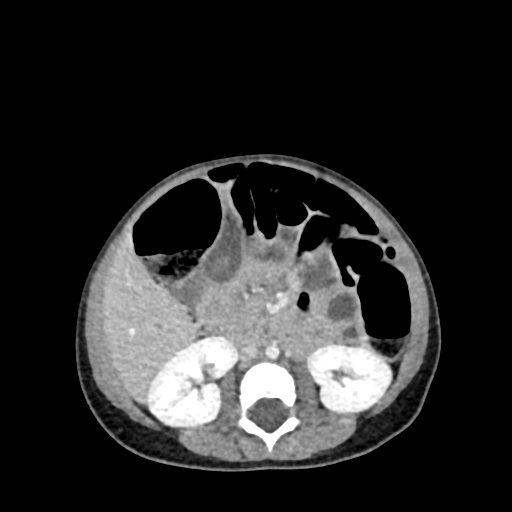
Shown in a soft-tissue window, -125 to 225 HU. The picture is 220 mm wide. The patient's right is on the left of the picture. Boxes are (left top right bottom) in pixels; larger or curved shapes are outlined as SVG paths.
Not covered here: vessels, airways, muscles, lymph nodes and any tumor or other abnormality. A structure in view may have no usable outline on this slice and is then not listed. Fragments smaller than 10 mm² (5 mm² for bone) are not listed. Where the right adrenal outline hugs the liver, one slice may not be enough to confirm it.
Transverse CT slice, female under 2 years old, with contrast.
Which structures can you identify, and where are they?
- Spinal canal: (253 397 286 429)
- Liver: outline M127 236L134 257L148 279L187 310L197 329L196 337L156 370L147 387L145 406L132 398L120 380L102 334L104 279Z; about 15.9 cm² on this slice
- Small intestine: outline M245 160L287 164L326 178L357 198L390 237L401 266L386 260L375 261L365 266L354 282L364 346L327 343L298 358H291L270 337H261L254 343L237 347L224 335L200 336L193 316L173 295L206 262L224 226L225 211L220 189L204 172L219 164Z; about 52.7 cm² on this slice
- Large intestine: outline M196 176L208 178L218 189L223 211L221 231L202 264L169 292L146 273L132 246L130 230L139 214L157 197Z; outline M377 262H387L400 269L407 279L409 288L411 332L403 353L395 362L387 360L368 346L358 304L357 280L365 268Z; about 21.6 cm² on this slice
- Right kidney: outline M210 336L226 338L238 356L236 363L217 379L205 371L203 373L205 382L215 383L219 388V411L213 420L199 425H166L148 407L150 385L160 369L173 357L197 340Z; about 10.2 cm² on this slice
- Left kidney: outline M328 345L365 348L387 363L391 370V381L376 403L362 411L345 414L336 413L324 406L320 399V386L310 373L307 358L314 350Z; about 8.3 cm² on this slice
- Skeleton: outline M265 362L282 367L289 374L293 381L295 398L290 406L279 397H260L246 408L245 417L269 434L273 433L291 417L298 421L291 430L277 438L271 449L268 448L266 442L260 436L246 431L239 423L243 411L240 401L242 380L253 366Z
- Outer skin contour: outline M262 154L300 158L340 174L359 186L407 235L427 271L439 316L441 345L429 390L415 418L400 433L362 455L338 463L305 469L208 471L147 459L123 447L109 435L94 416L80 385L74 338L78 304L86 276L110 233L159 182L195 164Z